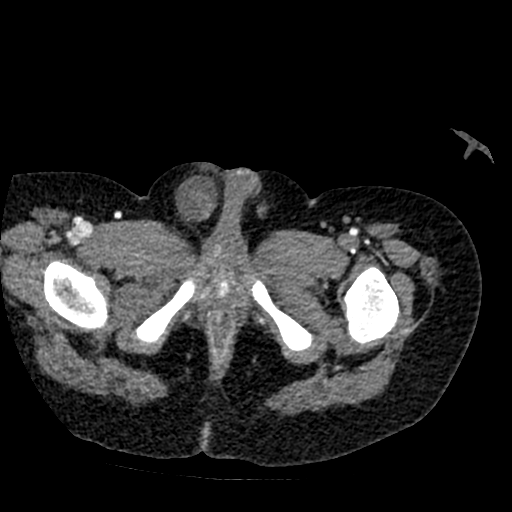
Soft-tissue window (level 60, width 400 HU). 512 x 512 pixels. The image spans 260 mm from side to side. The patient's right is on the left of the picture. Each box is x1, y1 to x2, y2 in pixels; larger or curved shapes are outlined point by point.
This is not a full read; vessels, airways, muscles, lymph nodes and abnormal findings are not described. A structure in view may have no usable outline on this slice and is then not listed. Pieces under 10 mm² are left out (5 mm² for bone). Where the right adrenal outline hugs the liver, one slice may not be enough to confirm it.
CT, axial slice, 4 y, male, IV contrast given.
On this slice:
Rectum at outline [217, 309, 229, 310, 235, 316, 235, 329, 229, 352, 226, 359, 218, 365, 215, 364, 212, 359, 207, 335, 208, 316, 211, 312]; 3.3 cm². Right proximal femur at outline [53, 262, 67, 265, 93, 280, 107, 309, 107, 318, 102, 326, 89, 328, 77, 325, 49, 304, 44, 295, 44, 279, 47, 267]; 7.5 cm². The left proximal femur is at outline [370, 267, 377, 268, 387, 280, 397, 299, 399, 312, 392, 327, 385, 335, 371, 341, 356, 343, 348, 330, 346, 306, 343, 298, 351, 284, 364, 270]; 8.0 cm². The other bones are at outline [188, 280, 190, 280, 194, 286, 193, 293, 191, 297, 170, 318, 163, 332, 154, 341, 147, 342, 140, 339, 137, 336, 136, 330, 152, 314, 169, 302, 180, 287]; outline [256, 281, 259, 281, 264, 286, 271, 302, 278, 310, 290, 317, 310, 334, 311, 342, 306, 348, 293, 350, 285, 343, 274, 319, 254, 298, 252, 287]. Skin surface at outline [191, 162, 270, 170, 289, 177, 312, 192, 350, 186, 401, 188, 436, 200, 458, 218, 473, 242, 479, 261, 479, 312, 469, 345, 452, 379, 422, 418, 346, 455, 290, 467, 266, 467, 208, 457, 161, 459, 131, 455, 83, 439, 64, 424, 30, 375, 1, 300, 1, 211, 10, 188, 19, 176, 30, 172, 76, 171, 104, 176, 133, 190, 141, 190, 171, 168].